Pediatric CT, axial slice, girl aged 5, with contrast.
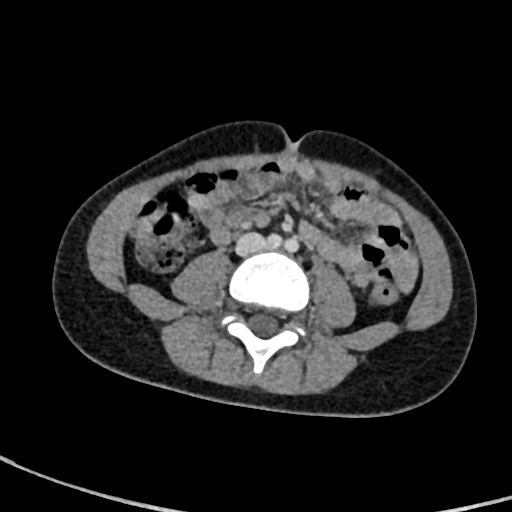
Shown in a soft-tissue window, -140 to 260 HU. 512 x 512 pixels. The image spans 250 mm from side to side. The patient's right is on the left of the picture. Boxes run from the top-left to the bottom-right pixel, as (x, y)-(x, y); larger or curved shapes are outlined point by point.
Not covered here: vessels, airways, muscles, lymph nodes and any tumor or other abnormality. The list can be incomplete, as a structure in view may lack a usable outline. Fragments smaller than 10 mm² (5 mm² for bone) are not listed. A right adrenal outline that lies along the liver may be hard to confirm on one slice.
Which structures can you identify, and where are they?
Small bowel: outline (287, 156) (311, 164) (319, 176) (333, 176) (348, 184) (367, 188) (396, 210) (402, 231) (418, 258) (417, 276) (409, 292) (402, 293) (390, 280) (370, 281) (365, 287) (359, 287) (345, 269) (318, 253) (299, 233) (299, 220) (313, 224) (344, 244) (357, 242) (370, 226) (359, 220) (341, 220) (334, 216) (328, 209) (330, 193) (318, 183) (303, 180) (294, 171) (287, 172) (284, 175) (286, 180) (277, 187) (255, 199) (241, 202) (246, 207) (260, 208) (268, 215) (269, 220) (264, 227) (260, 228) (247, 219) (230, 229) (227, 243) (216, 245) (211, 240) (188, 198) (209, 194) (224, 182) (235, 181) (246, 171)
Large bowel: outline (174, 192) (182, 196) (192, 207) (197, 227) (183, 240) (185, 257) (180, 266) (167, 274) (153, 273) (146, 270) (135, 257) (134, 240) (129, 232) (130, 223) (148, 198) (163, 202); (183, 168)-(240, 194); (368, 283)-(399, 305)
Bone: outline (237, 322) (242, 323) (257, 338) (261, 340) (269, 340) (286, 330) (294, 332) (297, 335) (297, 340) (291, 345) (285, 345) (278, 348) (265, 361) (261, 371) (259, 373) (256, 373) (254, 371) (254, 359) (248, 351) (246, 345) (240, 338) (228, 331) (228, 326) (232, 323); outline (270, 252) (287, 257) (296, 263) (304, 274) (308, 286) (308, 298) (300, 309) (289, 310) (253, 301) (246, 302) (235, 298) (230, 293) (230, 282) (236, 270) (247, 259)
Body surface (skin): outline (253, 119) (273, 122) (294, 134) (332, 130) (369, 144) (404, 169) (453, 226) (473, 275) (476, 323) (463, 366) (449, 386) (432, 400) (409, 411) (379, 417) (300, 415) (229, 405) (114, 373) (89, 359) (65, 334) (53, 304) (52, 274) (60, 240) (77, 209) (111, 179) (171, 144) (217, 124)